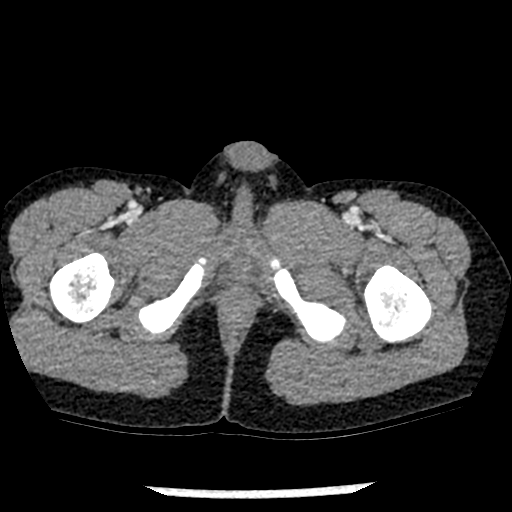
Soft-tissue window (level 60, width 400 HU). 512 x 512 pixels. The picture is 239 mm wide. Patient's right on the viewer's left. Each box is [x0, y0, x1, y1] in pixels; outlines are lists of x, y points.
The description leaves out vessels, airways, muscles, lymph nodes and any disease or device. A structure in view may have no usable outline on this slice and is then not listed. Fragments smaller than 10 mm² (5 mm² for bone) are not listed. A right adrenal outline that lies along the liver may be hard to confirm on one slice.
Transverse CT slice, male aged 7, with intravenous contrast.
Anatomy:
- Right proximal femur: outline 92,254 97,254 105,260 113,283 109,297 99,312 87,320 74,321 55,305 51,296 51,281 60,269
- Rectum: [231, 294, 243, 307]
- Left proximal femur: outline 386,266 400,272 416,284 429,302 429,316 423,325 400,340 384,339 378,334 372,323 365,298 366,288 374,274
- Other bones: outline 200,258 205,260 204,263 200,264 203,268 200,286 169,327 162,332 152,333 145,328 140,321 138,316 139,311 145,306 169,297 177,289 191,267 194,264 199,263; [271, 260, 279, 267]; outline 280,269 285,269 289,273 299,296 304,301 323,304 345,319 343,328 337,335 326,341 319,341 309,335 292,306 280,295 276,287 273,278
- Outer skin contour: outline 238,142 253,142 267,148 311,181 360,178 416,182 447,193 471,212 510,266 510,301 487,362 468,393 451,403 412,415 323,433 272,433 228,423 177,429 126,427 68,415 46,400 24,363 1,302 3,209 23,188 59,170 100,167 186,179 221,150